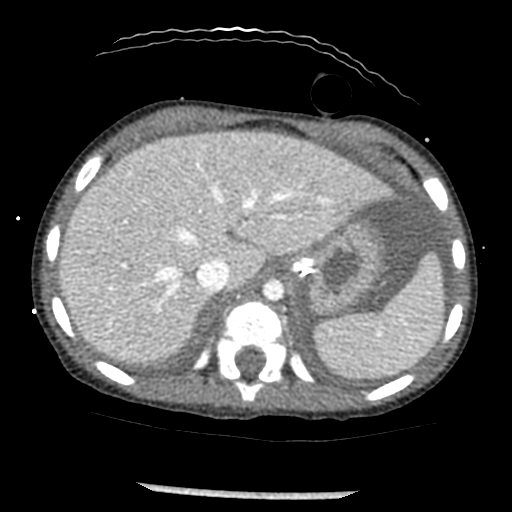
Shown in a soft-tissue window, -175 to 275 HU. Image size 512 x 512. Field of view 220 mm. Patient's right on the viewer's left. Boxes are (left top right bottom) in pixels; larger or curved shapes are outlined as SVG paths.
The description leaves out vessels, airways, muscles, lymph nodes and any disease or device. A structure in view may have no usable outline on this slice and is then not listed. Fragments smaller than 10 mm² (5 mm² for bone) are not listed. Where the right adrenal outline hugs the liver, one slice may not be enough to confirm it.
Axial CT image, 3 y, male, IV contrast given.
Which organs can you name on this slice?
Spinal canal, esophagus, liver, spleen and stomach.
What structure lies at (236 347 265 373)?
Spinal canal.
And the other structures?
Esophagus: (288 252 317 277); about 1.1 cm² on this slice
Liver: outline M222 131H263L311 142L366 170L396 195L366 203L310 245L287 254H268L254 276L237 286L226 287L230 269L225 261L210 259L204 262L197 269L195 279L210 295L199 309L191 334L180 350L154 363L136 364L113 359L97 350L80 333L62 294L60 257L70 217L87 190L133 150L165 138Z; about 82.9 cm² on this slice
Spleen: outline M430 251L435 252L439 259L444 294L441 333L430 351L411 367L384 377L349 378L329 369L314 345L316 325L331 318L379 312L408 283L420 259Z; about 17.1 cm² on this slice
Stomach: outline M358 219L372 221L381 233L384 259L379 274L369 288L343 312L336 315L316 313L310 303L309 286L318 267V252L338 230Z; about 9.4 cm² on this slice
Skeleton: (46 226 59 260); (52 297 73 336); (75 157 100 191); (96 362 133 385); (195 351 207 367); outline M248 302H260L266 305L280 321L281 332L275 342L285 348V356L279 369L280 378L278 380L266 382L259 378L266 363V356L260 347L252 343L243 345L234 355V363L239 371L238 377L227 378L220 371L218 344L221 339L225 338L226 319L234 308Z; (236 382 262 400); (291 355 312 381); (367 375 412 400); (424 178 447 210); (445 304 462 340); (452 240 465 268)
Outer skin contour: outline M172 99L205 100L290 112L370 116L406 132L435 157L447 174L469 225L476 256L477 299L466 344L452 367L434 386L395 410L371 417L228 420L117 399L84 384L66 369L39 323L32 298V253L41 217L64 173L93 139L134 110Z